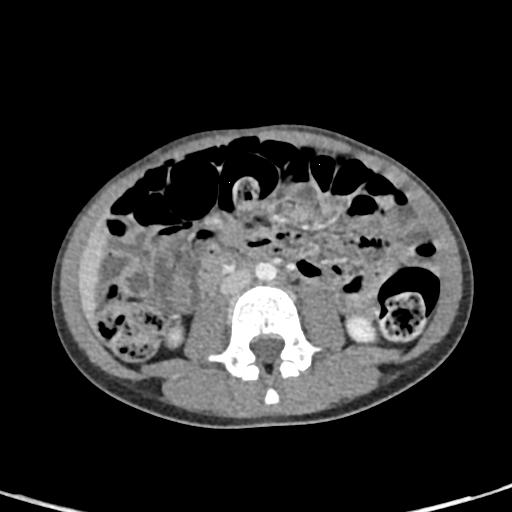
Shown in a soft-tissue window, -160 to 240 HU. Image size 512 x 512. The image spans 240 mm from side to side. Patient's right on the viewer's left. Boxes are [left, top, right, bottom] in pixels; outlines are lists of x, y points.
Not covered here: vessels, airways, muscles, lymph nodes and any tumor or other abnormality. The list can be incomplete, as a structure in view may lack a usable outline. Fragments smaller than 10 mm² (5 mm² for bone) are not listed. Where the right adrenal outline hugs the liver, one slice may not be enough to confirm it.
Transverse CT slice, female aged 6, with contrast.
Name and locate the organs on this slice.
[{"structure": "liver", "location": ["outline 102,214 104,215 104,218 100,230 100,248 93,290 93,320 90,324 86,320 81,306 78,289 78,266 88,236 94,224"], "area": "about 3.3 cm² on this slice"},
{"structure": "small intestine", "location": ["outline 239,134 259,134 293,142 299,155 306,160 320,152 340,152 369,162 412,200 437,244 441,270 410,262 387,274 374,289 374,321 362,314 342,315 325,289 292,279 290,275 296,265 281,256 226,274 213,293 201,300 188,316 175,321 155,305 131,297 118,278 107,281 94,300 103,229 113,199 152,164 with a hole 236,149 264,155 280,169 282,184 275,198 279,223 276,231 267,237 253,240 243,237 238,221 220,213 214,206 219,166 223,158"], "area": "about 82.1 cm² on this slice"},
{"structure": "large intestine", "location": ["outline 113,281 121,284 125,295 132,302 150,305 168,319 158,349 144,361 132,363 123,360 107,348 95,333 96,303 108,284", "outline 237,151 247,151 266,158 275,165 279,173 279,186 273,198 277,224 272,232 261,237 246,237 240,221 220,211 216,206 222,163 228,155", "[299, 145, 315, 158]", "outline 406,265 424,266 435,272 440,279 440,296 433,314 422,331 409,341 394,342 386,339 379,329 375,295 384,279"], "area": "about 27.2 cm² on this slice"},
{"structure": "right kidney", "location": ["[166, 325, 185, 349]"]},
{"structure": "left kidney", "location": ["[345, 316, 376, 344]"], "area": "about 1.5 cm² on this slice"},
{"structure": "skeleton", "location": ["outline 267,286 287,294 295,307 305,340 318,349 311,354 310,364 304,370 299,370 296,376 284,377 280,370 284,361 281,357 284,339 277,333 264,333 260,330 248,344 254,356 250,364 258,369 257,377 245,380 233,375 224,362 209,358 222,354 230,344 231,317 239,297 253,288", "[265, 389, 278, 403]"]},
{"structure": "outer skin contour", "location": ["outline 279,125 318,127 373,148 411,171 440,199 463,237 473,276 471,310 457,344 433,371 397,395 352,415 317,423 232,429 200,427 152,415 109,395 92,383 71,360 53,318 51,284 54,265 73,220 90,198 114,176 178,138 207,131 252,132"]}]